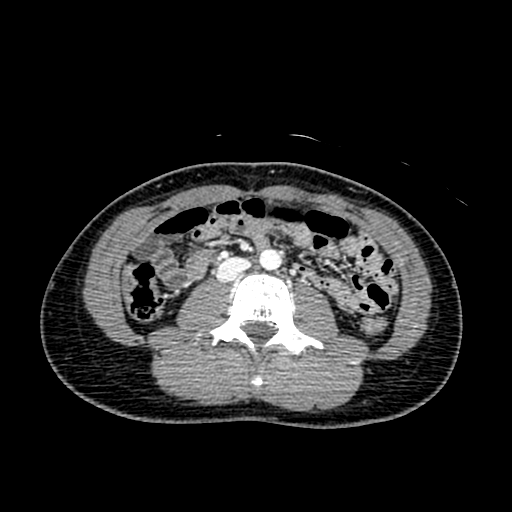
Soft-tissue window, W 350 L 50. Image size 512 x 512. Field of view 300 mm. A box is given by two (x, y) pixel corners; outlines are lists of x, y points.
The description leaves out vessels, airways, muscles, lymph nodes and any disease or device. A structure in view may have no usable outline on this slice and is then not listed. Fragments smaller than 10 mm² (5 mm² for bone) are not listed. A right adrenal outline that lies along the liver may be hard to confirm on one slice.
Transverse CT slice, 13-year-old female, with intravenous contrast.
Anatomy:
[{"structure": "small intestine", "location": ["outline (249, 198) (314, 206) (364, 229) (395, 265) (398, 292) (391, 307) (382, 313) (364, 315) (338, 305) (293, 262) (345, 281) (348, 274) (357, 269) (355, 259) (346, 254) (340, 259) (324, 257) (280, 234) (272, 235) (271, 245) (260, 250) (251, 238) (225, 232) (208, 240) (198, 240) (190, 233) (172, 240) (169, 245) (181, 267) (195, 249) (216, 248) (205, 276) (181, 291) (163, 283) (148, 260) (134, 258) (133, 250) (145, 236) (174, 214) (197, 206) (209, 207) (225, 200)"]},
{"structure": "large intestine", "location": ["outline (143, 261) (148, 262) (153, 267) (157, 288) (165, 299) (163, 315) (155, 321) (144, 324) (134, 321) (127, 314) (120, 284) (121, 272) (124, 265) (129, 262) (137, 264)", "outline (365, 315) (387, 316) (390, 319) (390, 324) (382, 334) (378, 336) (367, 336) (362, 333) (359, 326) (360, 317)"]},
{"structure": "bones", "location": ["outline (261, 275) (277, 278) (286, 286) (289, 285) (287, 290) (291, 294) (290, 299) (294, 306) (292, 312) (294, 325) (303, 334) (319, 341) (321, 348) (307, 345) (295, 353) (281, 343) (266, 345) (277, 333) (278, 328) (275, 322) (265, 319) (245, 320) (239, 326) (254, 345) (253, 348) (237, 338) (229, 341) (219, 339) (213, 344) (214, 336) (210, 332) (222, 325) (230, 316) (229, 308) (234, 298) (230, 295) (234, 284) (248, 277)", "(252, 377)-(262, 385)"]},
{"structure": "skin surface", "location": ["outline (203, 162) (306, 164) (369, 186) (412, 214) (446, 256) (461, 299) (461, 346) (455, 366) (440, 391) (425, 404) (396, 419) (358, 427) (310, 429) (259, 420) (147, 423) (104, 411) (69, 390) (49, 365) (40, 340) (40, 305) (58, 261) (90, 219) (117, 196) (165, 172)"]}]